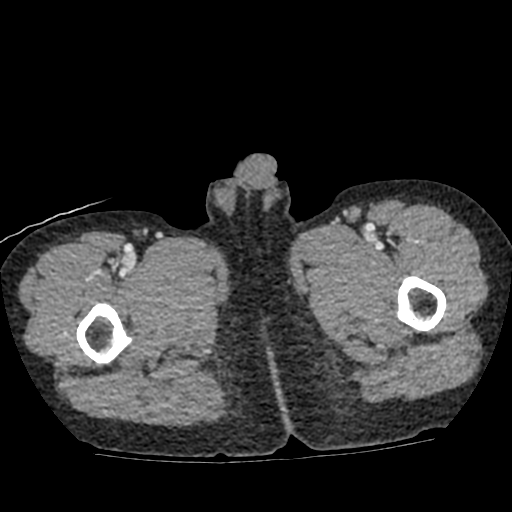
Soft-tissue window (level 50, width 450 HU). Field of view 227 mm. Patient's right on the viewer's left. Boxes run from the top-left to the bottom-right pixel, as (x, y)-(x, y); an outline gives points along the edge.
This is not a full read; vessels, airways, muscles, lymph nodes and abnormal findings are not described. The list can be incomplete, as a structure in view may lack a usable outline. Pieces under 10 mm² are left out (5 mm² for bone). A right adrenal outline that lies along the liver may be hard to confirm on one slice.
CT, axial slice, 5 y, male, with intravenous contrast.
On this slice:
The gonads are at (213, 184)-(237, 212); (262, 186)-(282, 210). The bone is at (76, 303)-(131, 363); (397, 276)-(446, 331). Body surface (skin): outline (252, 155) (263, 155) (273, 162) (294, 208) (301, 214) (317, 212) (343, 191) (360, 184) (399, 179) (428, 180) (467, 195) (510, 235) (510, 302) (477, 382) (457, 411) (442, 425) (414, 437) (382, 445) (321, 450) (292, 444) (259, 456) (168, 457) (111, 451) (87, 443) (57, 415) (28, 371) (1, 303) (4, 298) (1, 260) (39, 225) (91, 211) (141, 211) (177, 225) (191, 225) (203, 215) (213, 185).